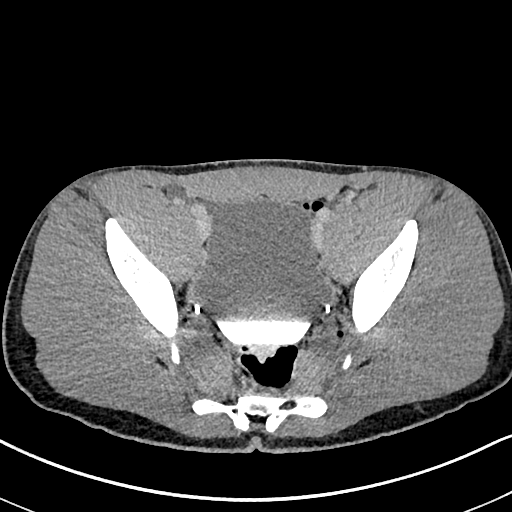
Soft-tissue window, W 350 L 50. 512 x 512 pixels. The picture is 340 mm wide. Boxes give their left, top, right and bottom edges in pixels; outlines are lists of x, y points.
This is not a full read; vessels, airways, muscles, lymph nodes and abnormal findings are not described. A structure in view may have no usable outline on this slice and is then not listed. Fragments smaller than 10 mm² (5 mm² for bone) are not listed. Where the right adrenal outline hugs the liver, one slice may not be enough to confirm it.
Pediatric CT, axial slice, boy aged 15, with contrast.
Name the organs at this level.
Large bowel, bladder and rectum.
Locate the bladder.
Outline (271, 199) (290, 202) (310, 214) (319, 268) (331, 284) (332, 293) (296, 343) (237, 345) (224, 336) (218, 324) (193, 299) (192, 289) (206, 256) (210, 217) (214, 209) (229, 201); area 69.3 cm².
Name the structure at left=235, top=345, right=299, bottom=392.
Rectum.
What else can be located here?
- Large bowel: left=236, top=345, right=257, bottom=353; left=302, top=199, right=324, bottom=213; area 1.5 cm²
- Bone: outline (109, 218) (113, 218) (119, 224) (132, 243) (168, 279) (177, 310) (175, 333) (171, 337) (166, 336) (150, 323) (115, 274) (105, 238) (105, 223); left=172, top=343, right=179, bottom=363; outline (245, 395) (284, 398) (285, 400) (278, 406) (279, 410) (287, 411) (293, 409) (297, 405) (296, 397) (317, 397) (327, 407) (316, 418) (289, 413) (271, 432) (265, 426) (267, 419) (271, 415) (269, 413) (261, 415) (246, 411) (244, 414) (248, 420) (248, 428) (242, 430) (235, 426) (233, 420) (225, 412) (197, 414) (192, 407) (196, 401) (203, 399) (211, 400) (224, 406) (235, 406) (238, 399); left=343, top=356, right=350, bottom=368; outline (411, 219) (417, 225) (418, 238) (408, 276) (383, 315) (369, 329) (360, 332) (352, 315) (356, 283) (368, 266)
- Body surface (skin): outline (248, 158) (410, 168) (439, 176) (468, 194) (490, 219) (510, 258) (510, 382) (478, 401) (419, 427) (365, 443) (308, 453) (198, 453) (156, 447) (92, 429) (34, 403) (14, 382) (1, 359) (1, 306) (24, 240) (44, 207) (78, 178) (106, 168) (140, 164) (161, 167)